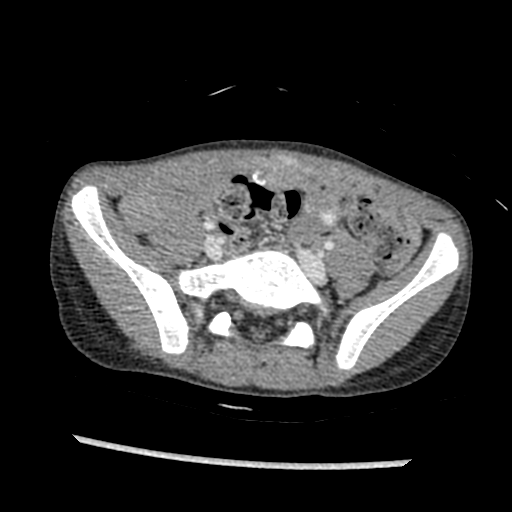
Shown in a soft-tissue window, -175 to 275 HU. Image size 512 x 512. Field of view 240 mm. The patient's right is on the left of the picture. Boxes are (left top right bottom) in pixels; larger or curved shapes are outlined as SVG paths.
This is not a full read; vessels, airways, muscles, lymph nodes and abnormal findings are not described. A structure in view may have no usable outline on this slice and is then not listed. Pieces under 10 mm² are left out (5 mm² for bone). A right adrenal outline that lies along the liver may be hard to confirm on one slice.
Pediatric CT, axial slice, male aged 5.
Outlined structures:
The large bowel is at outline M240 161L300 164L371 186L397 202L417 220L422 231L421 243L400 269L385 275L375 265L369 251L346 231L334 198L315 189L303 194L296 211L288 219L286 240L235 256L226 254L222 236L191 217L167 221L153 231L135 232L120 213L119 203L124 194L150 176L189 166Z. Small bowel: (289 192 343 245). Bone at outline M86 186L96 188L103 220L121 251L135 263L158 274L172 289L188 327V341L182 352L169 353L162 349L153 314L138 287L124 269L99 249L75 216L71 205L72 198Z; outline M264 251L281 252L291 258L316 291L319 303L300 302L287 308L264 306L247 301L232 287L215 289L203 298L185 293L178 282L182 271L212 267Z; (209 312 230 335); (283 322 313 347); outline M440 233L451 238L458 253L457 267L409 297L390 312L371 333L355 363L348 369L340 368L336 356L352 318L360 310L381 303L403 289L425 263Z. Body surface (skin): outline M231 139L296 141L330 148L434 194L457 210L471 238V292L460 332L447 355L433 370L413 383L380 393L351 397L256 398L228 395L167 377L109 369L76 349L60 322L49 266L54 215L67 181L80 168L93 162L144 158L195 144Z.